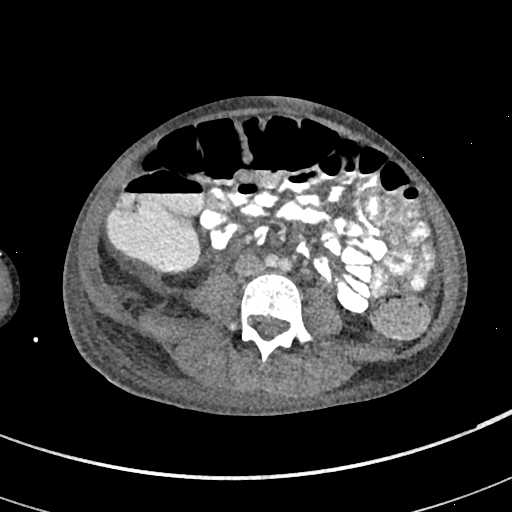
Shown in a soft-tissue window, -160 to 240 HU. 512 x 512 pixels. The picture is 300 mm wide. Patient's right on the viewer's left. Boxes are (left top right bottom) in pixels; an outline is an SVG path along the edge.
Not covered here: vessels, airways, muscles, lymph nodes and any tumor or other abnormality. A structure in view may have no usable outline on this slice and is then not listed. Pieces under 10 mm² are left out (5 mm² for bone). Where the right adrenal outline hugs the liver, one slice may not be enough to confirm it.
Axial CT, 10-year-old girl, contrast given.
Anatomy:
Small intestine: outline M344 136L373 146L405 168L422 196L435 239L434 270L425 292L390 291L377 298L365 313H355L342 306L323 275L304 256L294 252L297 233L315 234L314 225L282 218L271 219L264 245L257 246L252 232L248 230L233 236L226 249L211 250L203 245L196 221L205 207V192L213 182L233 181L243 170L305 172L321 164Z with a hole M327 179L335 180L337 184L329 188L326 199H321L318 194L305 193L306 188Z with a hole M346 188L354 190L355 220L331 216L324 208L329 202L335 203Z with a hole M283 192L294 197L277 212H266L263 208H270Z. The large intestine is at outline M262 114L310 118L336 130L341 137L322 161L307 169L246 168L240 169L233 179L211 181L203 191V207L194 220L201 255L188 269L174 273L149 269L132 261L114 246L106 230L110 208L154 143L168 132L193 122Z; outline M395 292L416 294L423 298L427 304L430 320L427 329L420 336L408 340L394 339L379 333L372 326L370 313L374 304L381 298Z. Skeleton at outline M271 274L282 276L295 286L299 295L303 327L310 338L301 341L295 335L288 347L276 346L263 360L257 344L252 339H242L241 306L247 286L258 277Z with a hole M260 313L285 319L290 323V328L272 340H263L245 322L249 314Z. The outer skin contour is at (1 253 19 324); outline M261 95L308 100L344 112L367 125L429 183L457 228L467 267V290L461 317L436 362L398 391L367 401L287 415L203 413L145 399L123 390L93 368L72 339L62 293L64 262L78 215L103 174L130 146L182 114L227 98Z.